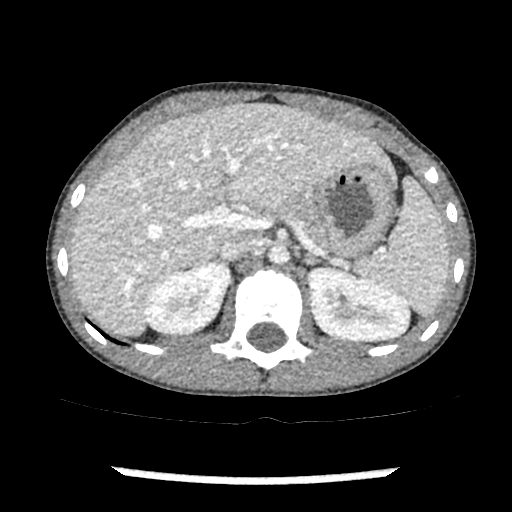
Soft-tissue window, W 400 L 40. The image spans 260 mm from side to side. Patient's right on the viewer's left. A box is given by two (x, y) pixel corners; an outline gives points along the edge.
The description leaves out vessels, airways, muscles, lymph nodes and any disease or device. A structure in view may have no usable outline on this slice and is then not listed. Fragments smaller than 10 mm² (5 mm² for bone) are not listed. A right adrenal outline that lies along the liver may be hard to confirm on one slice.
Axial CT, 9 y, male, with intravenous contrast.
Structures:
Spinal canal: outline (264, 322) (277, 324) (284, 330) (287, 335) (287, 340) (281, 346) (272, 350) (260, 350) (249, 343) (246, 336) (250, 328) (256, 324)
Liver: outline (250, 103) (289, 106) (366, 138) (390, 159) (397, 177) (397, 188) (385, 168) (362, 162) (343, 167) (316, 185) (266, 208) (231, 200) (188, 214) (181, 220) (183, 227) (221, 226) (243, 233) (223, 243) (215, 257) (157, 278) (143, 301) (145, 326) (140, 335) (129, 337) (108, 330) (84, 306) (72, 278) (71, 240) (86, 195) (117, 160) (157, 125) (209, 108)
Spleen: outline (407, 176) (415, 179) (432, 202) (447, 243) (445, 285) (437, 306) (426, 317) (402, 296) (353, 270) (356, 259) (388, 247) (390, 234) (403, 207) (402, 180)
Stomach: outline (355, 165) (382, 168) (393, 186) (395, 203) (390, 223) (381, 239) (359, 255) (342, 257) (332, 248) (318, 191) (327, 178)
Pancreas: outline (297, 196) (307, 196) (316, 203) (323, 219) (325, 232) (331, 251) (326, 250) (318, 244) (292, 217) (287, 214) (272, 211) (272, 208) (277, 204)
Right kidney: outline (207, 262) (223, 264) (229, 270) (227, 290) (214, 318) (200, 330) (184, 335) (166, 335) (153, 330) (144, 317) (144, 305) (154, 285) (166, 275)
Left kidney: outline (316, 268) (338, 270) (399, 296) (407, 304) (410, 313) (405, 331) (397, 337) (379, 341) (345, 341) (324, 332) (317, 324) (310, 304) (308, 279) (310, 272)
Bones: (58, 250)-(67, 273); (71, 185)-(84, 205); (86, 325)-(104, 343); (137, 344)-(161, 353); outline (260, 270) (272, 270) (282, 274) (296, 285) (301, 297) (301, 314) (295, 335) (298, 342) (309, 351) (302, 359) (285, 359) (270, 368) (246, 357) (229, 358) (212, 349) (214, 344) (222, 344) (231, 337) (236, 320) (238, 287) (244, 279) with a hole (260, 321) (272, 321) (279, 325) (288, 338) (285, 344) (270, 353) (253, 347) (247, 341) (246, 333); (371, 345)-(395, 355); (422, 322)-(437, 339); (425, 168)-(437, 182); (446, 204)-(457, 221); (454, 260)-(463, 280)
Skin surface: outline (206, 82) (287, 84) (371, 102) (393, 115) (442, 161) (455, 180) (469, 212) (475, 238) (475, 269) (469, 297) (457, 323) (427, 359) (391, 379) (347, 393) (304, 397) (213, 396) (173, 391) (130, 377) (94, 357) (75, 339) (55, 305) (46, 267) (49, 227) (64, 186) (88, 153) (136, 107) (172, 88)